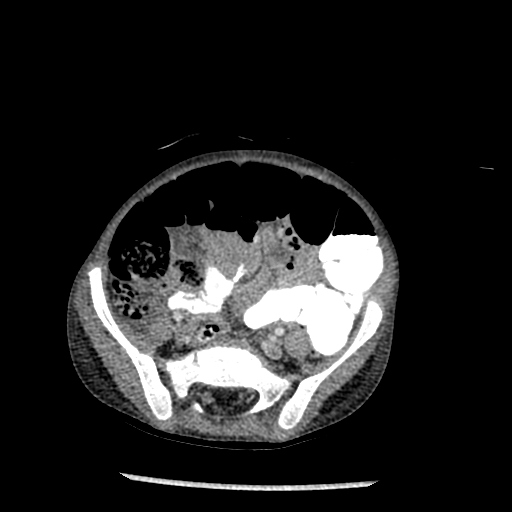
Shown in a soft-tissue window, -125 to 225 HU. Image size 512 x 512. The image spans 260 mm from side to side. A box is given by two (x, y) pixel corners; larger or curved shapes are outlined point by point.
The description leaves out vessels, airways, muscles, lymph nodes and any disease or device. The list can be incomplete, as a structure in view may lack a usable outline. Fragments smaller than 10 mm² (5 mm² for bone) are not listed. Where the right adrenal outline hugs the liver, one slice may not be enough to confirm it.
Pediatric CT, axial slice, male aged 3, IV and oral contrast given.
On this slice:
| Label | Position |
|---|---|
| Large intestine | outline (224, 160) (272, 162) (325, 184) (330, 183) (347, 193) (362, 208) (375, 234) (330, 234) (320, 244) (314, 245) (290, 233) (284, 221) (263, 220) (248, 240) (233, 236) (213, 238) (209, 234) (184, 236) (187, 254) (205, 265) (202, 282) (172, 293) (136, 313) (125, 311) (114, 298) (107, 278) (108, 247) (118, 223) (154, 188) (188, 170); (173, 320)-(222, 348) |
| Small intestine | outline (264, 224) (281, 230) (293, 241) (312, 247) (322, 245) (332, 235) (377, 238) (382, 256) (381, 274) (365, 291) (349, 336) (336, 352) (315, 356) (296, 351) (282, 332) (252, 328) (229, 308) (186, 317) (171, 313) (168, 306) (171, 296) (197, 288) (205, 280) (209, 267) (200, 252) (204, 243) (236, 240) (248, 244) |
| Skeleton | outline (95, 268) (99, 268) (100, 270) (105, 302) (113, 321) (123, 336) (141, 354) (147, 355) (152, 359) (159, 380) (169, 394) (171, 413) (165, 419) (157, 417) (154, 413) (147, 400) (138, 371) (132, 359) (125, 348) (104, 325) (95, 310) (89, 275); outline (216, 346) (247, 350) (258, 359) (263, 368) (286, 380) (287, 386) (270, 405) (257, 411) (252, 410) (260, 399) (260, 392) (249, 386) (214, 385) (196, 380) (186, 387) (185, 395) (180, 396) (176, 393) (171, 383) (172, 376) (166, 368) (168, 362) (180, 361) (193, 354) (191, 363) (198, 365) (197, 353); (194, 404)-(201, 412); outline (369, 301) (375, 302) (382, 312) (375, 331) (318, 384) (310, 396) (300, 418) (295, 424) (287, 428) (282, 427) (278, 422) (282, 410) (294, 395) (300, 383) (306, 378) (328, 369) (349, 349) (363, 323) |
| Outer skin contour | outline (246, 150) (290, 154) (330, 172) (385, 229) (399, 265) (391, 348) (385, 370) (373, 392) (360, 407) (337, 423) (276, 443) (215, 442) (183, 437) (159, 431) (124, 415) (86, 388) (74, 368) (67, 339) (67, 307) (74, 279) (92, 249) (135, 199) (159, 177) (180, 164) (202, 156) |